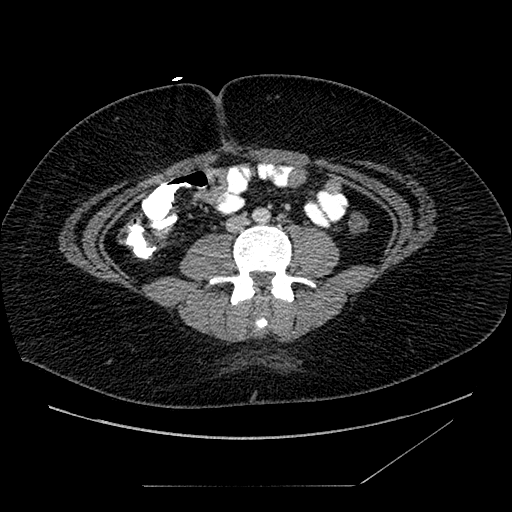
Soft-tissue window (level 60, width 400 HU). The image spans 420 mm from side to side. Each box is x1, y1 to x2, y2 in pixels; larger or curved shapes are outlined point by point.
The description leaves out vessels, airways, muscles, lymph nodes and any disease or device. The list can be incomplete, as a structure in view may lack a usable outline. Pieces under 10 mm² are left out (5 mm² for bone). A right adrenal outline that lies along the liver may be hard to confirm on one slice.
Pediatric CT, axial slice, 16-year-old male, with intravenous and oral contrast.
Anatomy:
- Small intestine: outline [245, 161, 300, 166, 307, 171, 308, 177, 297, 188, 251, 178, 243, 191, 243, 206, 228, 214, 217, 212, 207, 196, 179, 193, 175, 197, 177, 223, 167, 232, 156, 230, 142, 211, 146, 195, 163, 180, 178, 172]; outline [329, 178, 334, 178, 336, 180, 346, 197, 347, 207, 340, 218, 324, 229, 316, 225, 306, 215, 303, 207, 309, 195, 320, 188]
- Large intestine: outline [137, 214, 142, 217, 150, 232, 153, 235, 161, 238, 162, 240, 161, 250, 155, 256, 148, 259, 143, 259, 135, 256, 122, 244, 120, 240, 120, 233, 123, 227, 133, 216]; outline [356, 211, 361, 212, 368, 221, 367, 233, 357, 236, 351, 233, 347, 225, 347, 220, 349, 216]
- Bones: outline [255, 226, 276, 228, 287, 237, 291, 254, 285, 267, 286, 274, 293, 278, 305, 279, 312, 284, 299, 280, 293, 281, 290, 285, 293, 297, 289, 301, 273, 294, 274, 273, 272, 271, 251, 271, 249, 277, 252, 281, 253, 294, 237, 303, 232, 302, 234, 285, 230, 281, 211, 281, 214, 278, 235, 277, 239, 274, 239, 268, 234, 258, 234, 245, 241, 233]; x1=258 y1=319 x2=266 y2=326
- Skin surface: outline [255, 74, 310, 76, 366, 92, 420, 122, 471, 166, 491, 191, 510, 224, 510, 290, 496, 328, 464, 355, 394, 387, 348, 399, 298, 405, 250, 405, 201, 411, 143, 407, 89, 391, 26, 362, 14, 338, 1, 291, 1, 223, 41, 159, 81, 120, 131, 94, 179, 82, 217, 90, 236, 78]